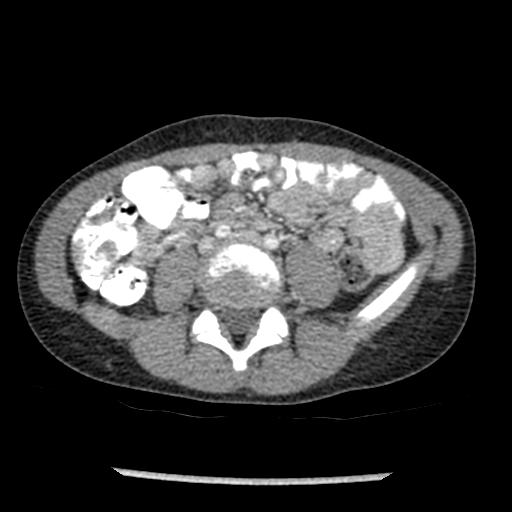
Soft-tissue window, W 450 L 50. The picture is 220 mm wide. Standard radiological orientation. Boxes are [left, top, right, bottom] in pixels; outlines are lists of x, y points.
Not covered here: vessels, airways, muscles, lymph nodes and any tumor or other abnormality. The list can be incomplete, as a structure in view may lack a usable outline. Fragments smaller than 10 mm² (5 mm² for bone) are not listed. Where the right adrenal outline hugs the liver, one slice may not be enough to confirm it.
Pediatric CT, axial slice, 4 y, female, with intravenous and oral contrast.
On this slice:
Small intestine: outline 253,150 267,150 306,160 352,161 381,175 405,211 402,231 404,255 399,265 379,272 356,243 347,243 333,254 322,251 274,212 266,203 266,195 257,190 248,191 236,205 206,221 194,244 172,248 149,265 143,265 136,259 142,212 138,204 120,190 123,179 130,172 152,165 167,169 189,167
Large intestine: outline 108,193 117,193 131,200 141,213 136,230 136,248 131,258 142,266 146,279 139,296 127,303 110,302 88,290 74,271 69,250 70,241 84,215 100,196; [336, 245, 373, 293]
Skeleton: outline 270,308 277,310 283,317 287,325 287,334 281,338 279,343 267,345 254,352 246,360 246,367 242,370 236,370 234,368 231,357 223,350 209,343 197,340 197,335 192,330 195,320 202,312 207,310 215,316 220,334 230,344 231,348 235,351 241,351 249,345 252,338 256,335 263,314; outline 228,247 257,248 261,254 267,256 273,267 277,270 279,276 278,279 274,280 273,278 268,285 262,285 262,283 267,280 267,273 264,275 256,275 253,272 250,272 247,264 241,264 238,266 234,262 229,265 222,265 221,268 216,267 215,269 217,270 218,275 213,276 208,271 209,268 217,263 216,260 218,256 224,248; outline 410,268 413,268 415,270 411,281 390,305 379,315 371,319 366,319 364,316 359,315 359,313 366,306 369,305 404,272
Outer skin contour: outline 210,114 296,117 332,124 409,158 455,192 467,210 473,229 475,283 467,319 455,341 438,359 417,373 386,385 306,403 271,406 207,403 118,387 79,373 45,348 24,315 17,284 20,246 36,211 65,180 102,156 167,124